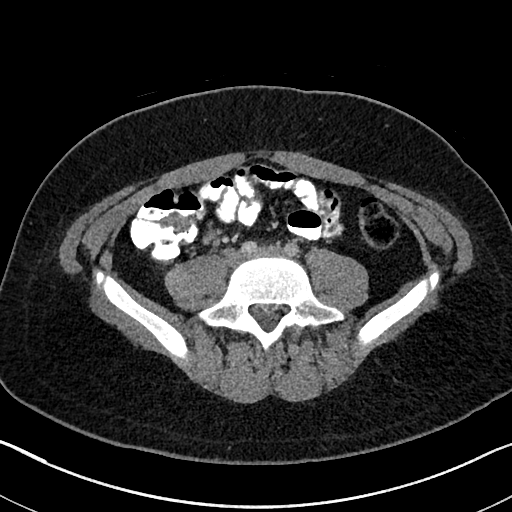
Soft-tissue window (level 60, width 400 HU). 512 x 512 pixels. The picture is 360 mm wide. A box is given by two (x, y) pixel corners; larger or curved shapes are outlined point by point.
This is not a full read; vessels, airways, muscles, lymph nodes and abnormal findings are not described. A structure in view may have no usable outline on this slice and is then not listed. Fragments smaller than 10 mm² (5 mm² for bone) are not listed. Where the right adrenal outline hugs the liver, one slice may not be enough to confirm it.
Axial CT, 13-year-old male, with contrast.
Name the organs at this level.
Small intestine and large intestine.
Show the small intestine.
Outline (249, 162) (265, 164) (280, 171) (294, 171) (318, 184) (337, 188) (343, 202) (345, 225) (342, 234) (336, 238) (310, 241) (291, 233) (283, 209) (293, 198) (290, 190) (275, 190) (264, 184) (256, 187) (263, 203) (251, 228) (240, 222) (225, 224) (217, 220) (215, 204) (205, 200) (197, 188) (215, 176) (230, 177).
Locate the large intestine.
Outline (169, 187) (191, 190) (198, 194) (205, 203) (206, 214) (197, 224) (198, 233) (195, 238) (182, 250) (173, 264) (165, 266) (152, 260) (133, 245) (129, 229) (145, 200); (357, 195)-(400, 251).
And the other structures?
Bones: (96, 272)-(103, 283); outline (107, 277) (110, 277) (116, 282) (136, 303) (161, 318) (180, 334) (186, 348) (186, 352) (183, 357) (172, 353) (142, 323) (119, 308) (109, 299) (104, 290) (104, 284); outline (258, 258) (284, 258) (296, 263) (305, 272) (313, 296) (324, 306) (335, 308) (342, 314) (342, 319) (316, 325) (286, 325) (266, 348) (249, 331) (209, 324) (200, 313) (223, 298) (232, 274) (241, 264) with a hole (251, 303) (287, 303) (291, 310) (271, 332) (266, 333) (248, 313) (247, 307); outline (423, 280) (426, 281) (426, 292) (421, 301) (412, 310) (390, 325) (375, 338) (364, 343) (360, 339) (360, 330) (374, 316) (399, 301); (430, 273)-(438, 288)
Skin surface: outline (250, 85) (348, 92) (399, 108) (442, 136) (485, 181) (511, 222) (510, 393) (449, 427) (390, 449) (294, 465) (216, 465) (180, 461) (97, 441) (35, 413) (1, 387) (1, 274) (24, 214) (52, 168) (81, 139) (123, 114) (201, 90)